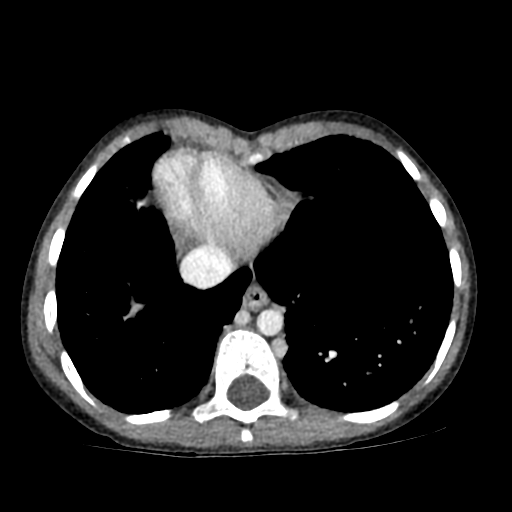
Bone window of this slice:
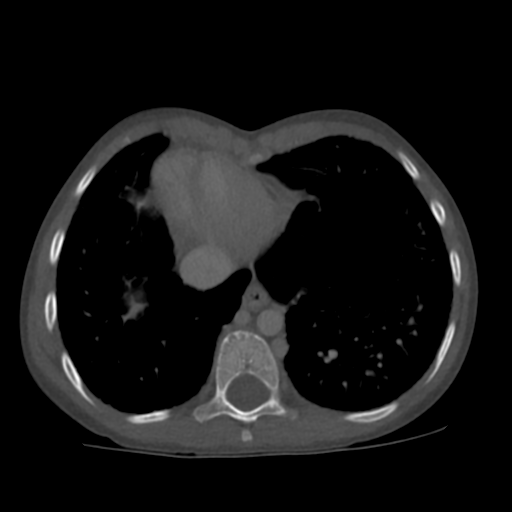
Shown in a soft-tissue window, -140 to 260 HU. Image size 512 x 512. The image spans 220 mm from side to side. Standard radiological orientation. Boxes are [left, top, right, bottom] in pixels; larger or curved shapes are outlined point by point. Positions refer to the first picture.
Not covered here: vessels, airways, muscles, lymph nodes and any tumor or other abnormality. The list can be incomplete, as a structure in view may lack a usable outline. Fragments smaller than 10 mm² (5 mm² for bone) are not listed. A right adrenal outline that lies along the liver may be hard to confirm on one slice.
Axial CT image, male, 7 years old, with intravenous contrast.
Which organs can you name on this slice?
Right lung, heart, spinal canal, esophagus and left lung.
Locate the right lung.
Outline 158,133 168,139 168,145 153,160 143,193 137,193 129,185 124,188 129,191 127,201 137,214 145,210 161,220 172,243 172,269 186,286 203,292 242,269 247,269 251,278 233,317 221,327 215,340 211,368 199,390 178,405 130,413 105,403 88,388 64,345 58,325 56,270 72,217 94,177 123,148 with a hole 125,279 132,280 133,291 140,289 144,293 148,305 134,320 124,322 121,315 127,310 123,298 127,290; 54.1 cm².
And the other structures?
- Heart: outline 173,148 233,154 256,171 276,180 291,199 289,215 278,234 243,263 233,262 214,247 177,252 172,230 153,184 156,161; 21.3 cm²
- Spinal canal: [230, 376, 263, 407]
- Esophagus: [244, 284, 268, 312]
- Left lung: outline 340,135 382,148 410,176 441,231 452,282 447,325 427,369 395,399 361,411 323,407 298,392 284,368 284,357 289,348 285,322 288,308 270,296 259,281 255,268 260,256 286,229 297,206 315,198 303,189 290,188 274,175 258,170 257,166 275,154 with a hole 329,349 335,349 338,355 326,363 317,353 321,351 325,355; 72.5 cm²
- Bones: [43, 291, 56, 331]; [48, 228, 64, 265]; outline 63,352 65,352 70,359 80,378 85,393 92,400 93,404 87,401 77,391 65,374 61,363 61,355; [73, 165, 96, 197]; [123, 137, 129, 142]; [126, 410, 169, 424]; outline 236,330 257,334 269,347 277,366 279,402 287,413 285,415 266,413 250,422 221,414 200,422 193,414 215,395 215,368 220,344 226,335 with a hole 244,372 255,375 271,392 265,402 247,411 237,408 226,398 230,382; [242, 430, 251, 440]; outline 394,402 397,403 397,407 390,414 374,422 360,423 344,419 344,416 348,414 376,410; [398, 152, 420, 179]; outline 452,321 454,322 455,329 450,346 439,368 432,378 426,382 435,366 438,352 444,340 446,331; [430, 198, 446, 225]; [450, 248, 461, 285]
- Skin surface: outline 159,109 200,112 242,128 259,128 310,112 354,112 385,125 424,162 446,190 461,218 471,247 476,281 475,312 467,349 449,384 427,408 389,433 332,451 239,457 160,455 128,449 92,431 44,392 26,361 20,323 24,279 40,229 62,189 97,143 128,118